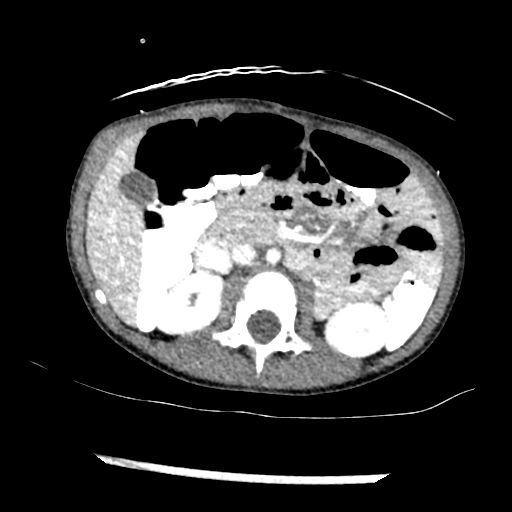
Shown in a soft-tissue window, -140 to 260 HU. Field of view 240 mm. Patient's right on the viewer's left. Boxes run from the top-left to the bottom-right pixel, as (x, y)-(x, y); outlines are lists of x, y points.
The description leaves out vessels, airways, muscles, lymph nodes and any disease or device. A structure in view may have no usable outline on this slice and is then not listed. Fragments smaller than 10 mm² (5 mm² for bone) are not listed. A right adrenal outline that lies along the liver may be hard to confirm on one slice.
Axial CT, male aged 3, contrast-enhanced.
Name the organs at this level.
Spinal canal, liver, gallbladder, pancreas, duodenum, small intestine, large intestine, right kidney and left kidney.
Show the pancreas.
Outline (223, 215) (261, 215) (273, 219) (278, 225) (274, 233) (274, 242) (267, 246) (258, 246) (239, 241) (230, 247) (224, 241) (208, 231) (214, 221).
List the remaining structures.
- Spinal canal: outline (263, 309) (268, 309) (274, 312) (278, 316) (281, 326) (278, 333) (266, 343) (261, 343) (253, 338) (248, 332) (246, 325) (248, 318) (253, 313)
- Liver: outline (137, 130) (140, 134) (133, 150) (132, 166) (124, 170) (115, 182) (119, 195) (141, 211) (142, 257) (135, 322) (131, 326) (115, 311) (95, 278) (86, 247) (86, 216) (94, 182) (106, 157) (119, 142)
- Gallbladder: outline (130, 170) (136, 171) (153, 181) (156, 195) (155, 199) (150, 204) (145, 206) (134, 204) (124, 198) (120, 193) (117, 187) (117, 182) (123, 174)
- Duodenum: outline (204, 233) (211, 234) (221, 240) (228, 247) (232, 261) (232, 267) (228, 274) (222, 275) (213, 271) (196, 270) (193, 262) (194, 248) (196, 243)
- Small intestine: outline (307, 149) (321, 161) (333, 180) (367, 206) (376, 202) (380, 190) (395, 188) (414, 173) (418, 175) (435, 202) (443, 231) (444, 263) (438, 287) (405, 269) (383, 299) (344, 303) (324, 320) (315, 318) (312, 284) (286, 268) (281, 261) (284, 253) (280, 243) (297, 234) (303, 225) (291, 220) (277, 220) (264, 213) (219, 214) (214, 204) (219, 191) (259, 184) (265, 175) (280, 183) (288, 182) (301, 165)
- Large intestine: outline (242, 111) (285, 114) (309, 127) (325, 128) (365, 142) (405, 160) (411, 167) (411, 173) (399, 185) (379, 189) (373, 203) (368, 204) (342, 186) (328, 173) (322, 160) (310, 148) (303, 146) (301, 161) (286, 181) (263, 172) (256, 183) (218, 190) (213, 197) (216, 218) (195, 243) (191, 272) (164, 292) (154, 312) (153, 329) (141, 331) (136, 322) (144, 253) (142, 211) (157, 199) (157, 188) (149, 176) (134, 167) (136, 145) (144, 131) (158, 122); outline (406, 271) (423, 280) (436, 293) (421, 323) (410, 338) (399, 348) (387, 351) (386, 345) (390, 339) (391, 321) (381, 302) (392, 292)
- Right kidney: outline (195, 273) (212, 273) (221, 277) (223, 287) (219, 312) (209, 324) (197, 331) (184, 334) (170, 334) (162, 331) (155, 321) (160, 302) (175, 283)
- Left kidney: outline (360, 301) (371, 301) (379, 305) (388, 318) (390, 329) (388, 339) (382, 347) (367, 355) (353, 357) (333, 349) (326, 341) (324, 329) (336, 309)
- Skeleton: (97, 291)-(103, 300); outline (265, 271) (280, 273) (292, 285) (296, 300) (293, 330) (310, 348) (297, 354) (292, 349) (272, 351) (264, 358) (262, 368) (258, 372) (256, 352) (253, 347) (247, 344) (236, 347) (223, 345) (212, 335) (215, 332) (228, 330) (233, 325) (236, 305) (244, 297) (243, 290) (248, 281) with a hole (258, 309) (271, 310) (281, 324) (279, 333) (265, 345) (257, 344) (246, 327) (249, 316)
- Outer skin contour: outline (211, 98) (248, 100) (364, 128) (411, 150) (437, 172) (461, 221) (463, 274) (441, 330) (416, 358) (383, 377) (330, 393) (276, 395) (231, 391) (189, 383) (157, 369) (120, 346) (96, 322) (76, 284) (66, 245) (72, 185) (88, 145) (102, 128) (125, 116)